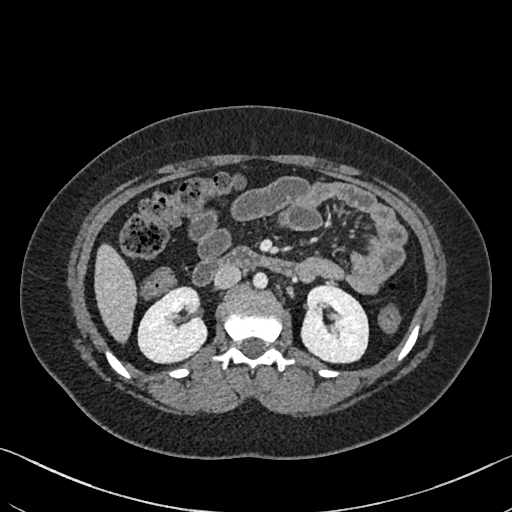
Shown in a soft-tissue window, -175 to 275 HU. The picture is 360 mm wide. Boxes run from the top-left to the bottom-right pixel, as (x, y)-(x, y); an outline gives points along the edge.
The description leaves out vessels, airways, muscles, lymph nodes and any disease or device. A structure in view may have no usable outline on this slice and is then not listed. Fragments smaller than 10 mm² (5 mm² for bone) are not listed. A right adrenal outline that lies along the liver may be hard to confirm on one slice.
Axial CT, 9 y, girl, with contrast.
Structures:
Vertebral canal at (241, 337)-(265, 358). The liver is at outline (104, 243) (112, 246) (120, 255) (131, 272) (135, 283) (136, 299) (133, 321) (129, 336) (124, 343) (119, 342) (107, 328) (96, 300) (94, 286) (96, 255) (99, 247). The duodenum is at outline (241, 245) (249, 248) (260, 256) (296, 263) (295, 275) (290, 276) (279, 273) (265, 266) (242, 268) (231, 263) (224, 263) (216, 270) (209, 283) (198, 286) (192, 281) (192, 275) (199, 263) (221, 258) (233, 248). Small bowel at (190, 209)-(230, 259); outline (281, 177) (304, 178) (311, 183) (350, 184) (369, 192) (379, 204) (393, 212) (395, 220) (407, 232) (407, 242) (403, 246) (405, 258) (375, 295) (359, 293) (344, 279) (317, 277) (305, 283) (299, 276) (299, 264) (313, 256) (326, 258) (349, 274) (353, 269) (349, 253) (366, 256) (367, 237) (379, 236) (368, 214) (339, 197) (331, 196) (317, 204) (322, 224) (312, 230) (283, 227) (277, 213) (247, 221) (238, 221) (232, 216) (231, 205) (244, 192) (262, 189). The large bowel is at outline (218, 171) (244, 174) (246, 188) (221, 195) (221, 198) (228, 200) (224, 206) (219, 206) (218, 198) (214, 197) (205, 202) (201, 211) (183, 216) (182, 223) (170, 229) (169, 239) (156, 257) (134, 259) (123, 254) (119, 242) (120, 230) (126, 220) (138, 211) (136, 204) (142, 198) (149, 197) (155, 190) (170, 195) (186, 178) (210, 178); (138, 265)-(177, 301); (378, 302)-(401, 334); (386, 282)-(397, 292). The right kidney is at outline (187, 286) (197, 293) (199, 306) (191, 313) (182, 307) (172, 321) (179, 326) (193, 318) (200, 318) (206, 329) (206, 339) (197, 351) (184, 359) (166, 363) (156, 362) (140, 350) (139, 324) (146, 311) (162, 297) (173, 290). Left kidney: outline (321, 285) (334, 286) (348, 293) (365, 312) (368, 342) (363, 355) (356, 361) (349, 363) (325, 361) (313, 354) (301, 339) (302, 323) (309, 309) (307, 296) (312, 289). Bone at outline (107, 352) (109, 352) (124, 367) (129, 374) (129, 377) (122, 375) (112, 367) (108, 361) (106, 355); (170, 368)-(188, 377); outline (233, 347) (240, 351) (250, 360) (257, 359) (272, 348) (280, 353) (285, 360) (292, 359) (294, 361) (293, 363) (286, 364) (283, 367) (283, 369) (280, 370) (278, 368) (278, 363) (275, 360) (270, 364) (259, 363) (252, 367) (246, 362) (235, 363) (233, 358) (230, 357) (224, 368) (224, 362) (222, 360) (214, 359) (214, 357) (223, 355); (225, 314)-(281, 342); (319, 369)-(337, 377); outline (416, 326) (418, 327) (417, 336) (413, 345) (408, 352) (399, 359) (398, 356) (400, 352). Body surface (skin): outline (226, 106) (276, 106) (304, 110) (371, 130) (428, 166) (457, 196) (477, 225) (491, 272) (491, 301) (485, 327) (473, 352) (444, 393) (397, 431) (353, 449) (303, 459) (198, 459) (167, 455) (129, 443) (99, 426) (36, 357) (22, 321) (20, 280) (28, 244) (50, 202) (82, 168) (122, 138) (171, 116).